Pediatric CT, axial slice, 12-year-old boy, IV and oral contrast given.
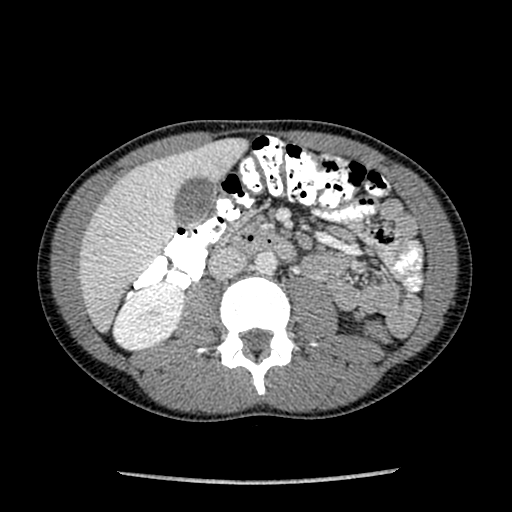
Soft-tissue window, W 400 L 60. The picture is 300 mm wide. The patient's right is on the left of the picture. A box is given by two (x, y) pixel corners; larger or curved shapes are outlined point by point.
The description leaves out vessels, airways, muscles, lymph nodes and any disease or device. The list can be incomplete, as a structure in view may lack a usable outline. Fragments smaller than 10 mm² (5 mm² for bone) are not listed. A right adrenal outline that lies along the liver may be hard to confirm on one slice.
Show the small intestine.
Outline (362, 195) (371, 195) (379, 201) (390, 197) (399, 199) (418, 224) (413, 238) (424, 249) (423, 284) (416, 293) (422, 301) (422, 308) (407, 339) (397, 338) (392, 333) (383, 313) (369, 313) (358, 305) (349, 311) (342, 309) (325, 283) (305, 277) (299, 270) (302, 255) (334, 251) (353, 258) (347, 270) (353, 287) (362, 290) (381, 281) (392, 281) (392, 275) (381, 259) (351, 229) (311, 211) (334, 211).
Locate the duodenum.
Outline (242, 225) (255, 226) (281, 234) (294, 247) (297, 254) (296, 259) (290, 262) (285, 262) (269, 248) (262, 249) (251, 254) (241, 252) (234, 246) (232, 234) (237, 227).
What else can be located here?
- Liver: outline (238, 137) (246, 139) (247, 146) (216, 182) (204, 175) (192, 174) (178, 185) (172, 202) (175, 229) (129, 282) (107, 330) (99, 331) (84, 303) (78, 266) (87, 224) (106, 193) (122, 175) (141, 163) (208, 142)
- Gallbladder: outline (191, 177) (203, 177) (208, 179) (215, 186) (216, 194) (215, 199) (204, 218) (194, 226) (185, 226) (180, 224) (174, 217) (174, 198) (183, 182)
- Large intestine: outline (258, 134) (362, 162) (385, 177) (390, 192) (379, 196) (361, 189) (352, 199) (333, 209) (308, 207) (266, 193) (209, 248) (205, 267) (196, 281) (182, 288) (173, 281) (160, 280) (129, 294) (132, 284) (166, 247) (179, 226) (195, 228) (206, 219) (218, 199) (219, 183) (251, 150); outline (369, 318) (379, 318) (385, 324) (392, 338) (391, 343) (383, 343) (364, 334) (363, 326) (365, 321)
- Right kidney: outline (163, 282) (178, 285) (184, 296) (183, 310) (176, 327) (166, 339) (159, 343) (137, 350) (122, 347) (113, 335) (114, 322) (119, 310) (136, 292)
- Bones: outline (246, 278) (272, 282) (285, 295) (289, 305) (289, 317) (284, 329) (292, 344) (291, 356) (284, 365) (273, 365) (265, 372) (262, 393) (256, 389) (251, 372) (240, 365) (225, 365) (219, 350) (229, 332) (220, 315) (223, 295) (230, 286) with a hole (254, 327) (268, 329) (273, 333) (270, 355) (258, 364) (243, 355) (242, 343) (238, 337) (240, 332)
- Skin surface: outline (208, 119) (303, 119) (347, 126) (400, 151) (441, 186) (455, 206) (467, 234) (471, 251) (471, 290) (465, 313) (454, 335) (411, 380) (367, 407) (336, 417) (295, 419) (260, 416) (189, 422) (162, 417) (122, 399) (89, 376) (63, 349) (44, 315) (37, 282) (40, 240) (56, 203) (85, 169) (127, 141) (169, 124)